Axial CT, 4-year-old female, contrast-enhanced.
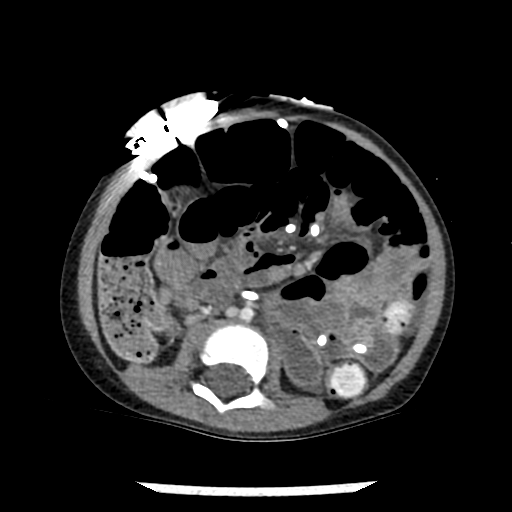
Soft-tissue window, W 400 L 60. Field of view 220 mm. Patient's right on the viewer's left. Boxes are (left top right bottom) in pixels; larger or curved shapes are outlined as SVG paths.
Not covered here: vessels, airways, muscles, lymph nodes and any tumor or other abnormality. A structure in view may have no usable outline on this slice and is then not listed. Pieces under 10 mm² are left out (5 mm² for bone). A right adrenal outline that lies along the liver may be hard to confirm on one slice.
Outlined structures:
[{"structure": "large intestine", "location": ["outline M136 178L156 185L171 214L169 231L149 260L154 296L167 321L158 334L156 354L149 362L127 361L113 352L102 331L96 297L97 257L104 230L118 200Z", "(323 360 367 399)", "outline M423 271H426L429 276L427 289L418 302L412 326L404 335L399 336L386 326L383 318V312L392 301L406 300L408 298L412 281L419 272Z"], "area": "about 23.8 cm² on this slice"},
{"structure": "small intestine", "location": ["outline M262 117H271L284 128L312 119L341 130L395 170L408 185L423 213L429 242V267L412 276L406 297L390 300L381 311L384 326L401 344L396 359L384 372L374 374L354 359L342 358L324 366L322 393L297 386L284 373L280 344L261 320L260 295L250 289L239 291L224 310L205 303L188 313L183 319L182 331L176 336L163 332L168 317L156 297L151 259L170 233L173 215L150 166L165 151L189 142L203 132L235 121Z"], "area": "about 96.3 cm² on this slice"},
{"structure": "skeleton", "location": ["outline M194 384H199L209 389L224 405L238 398L249 395L255 389L264 398V403L262 405H256L253 407L230 408L221 412L205 398L197 395L194 392Z", "(202 325 267 383)"]},
{"structure": "outer skin contour", "location": ["outline M189 94H201L225 103L262 96H285L324 106L360 123L380 137L408 167L431 201L445 228L453 256L451 314L425 378L412 397L393 413L368 423L304 439H221L159 423L126 409L101 392L80 368L66 340L60 311L62 269L72 233L96 186L125 159L136 123L160 106Z"]}]